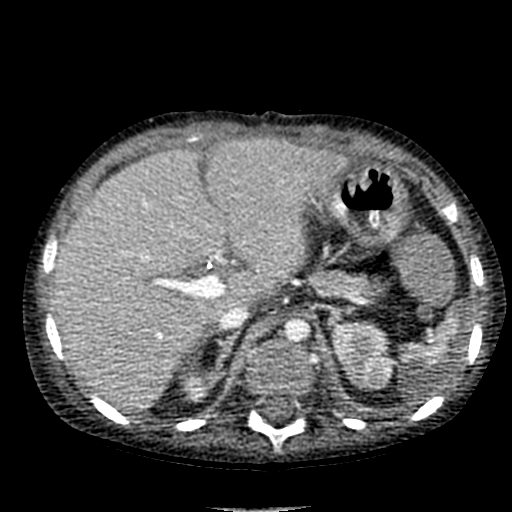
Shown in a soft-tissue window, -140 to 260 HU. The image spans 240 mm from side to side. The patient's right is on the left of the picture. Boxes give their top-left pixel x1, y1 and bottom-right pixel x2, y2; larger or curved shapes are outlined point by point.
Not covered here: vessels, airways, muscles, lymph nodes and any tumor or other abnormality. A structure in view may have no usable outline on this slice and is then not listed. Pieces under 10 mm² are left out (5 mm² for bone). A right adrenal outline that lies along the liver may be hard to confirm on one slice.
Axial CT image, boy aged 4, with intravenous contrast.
On this slice:
Vertebral canal at x1=264 y1=394 x2=294 y2=421. Liver: outline [242, 138, 278, 140, 321, 150, 342, 157, 345, 163, 305, 203, 305, 250, 298, 268, 271, 289, 222, 311, 177, 366, 152, 406, 139, 412, 119, 409, 87, 384, 72, 361, 58, 329, 54, 285, 66, 237, 94, 191, 130, 164, 165, 150, 187, 149, 203, 153, 218, 144]; area 104.2 cm². Spleen: outline [468, 294, 473, 302, 471, 326, 455, 371, 445, 385, 430, 397, 413, 402, 403, 400, 397, 385, 400, 346, 408, 342, 423, 343, 432, 338, 447, 310]; area 9.9 cm². Stomach at outline [363, 161, 379, 162, 390, 167, 401, 180, 410, 200, 411, 214, 407, 226, 395, 239, 381, 245, 368, 245, 356, 240, 336, 220, 328, 200, 323, 196, 346, 168]; area 11.9 cm². Pancreas: x1=307 y1=270 x2=387 y2=298; x1=416 y1=306 x2=434 y2=322; area 4.2 cm². The large bowel is at outline [415, 231, 428, 231, 440, 236, 453, 257, 456, 274, 455, 287, 451, 297, 442, 305, 427, 305, 411, 296, 402, 285, 400, 272, 392, 263, 392, 245]; area 8.2 cm². Right adrenal: x1=215 y1=338 x2=233 y2=371. The left adrenal is at x1=321 y1=304 x2=352 y2=325. The right kidney is at x1=179 y1=367 x2=214 y2=401; area 2.1 cm². Left kidney at outline [349, 321, 365, 321, 375, 324, 387, 337, 392, 375, 389, 382, 380, 389, 360, 390, 346, 378, 340, 367, 334, 352, 332, 335, 339, 324]; area 7.4 cm². Bone: x1=43 y1=242 x2=56 y2=271; x1=46 y1=317 x2=63 y2=358; x1=92 y1=396 x2=127 y2=423; x1=178 y1=419 x2=204 y2=431; outline [252, 412, 256, 413, 264, 423, 276, 430, 282, 429, 293, 424, 297, 420, 303, 421, 303, 429, 299, 433, 289, 435, 286, 437, 281, 443, 280, 450, 277, 451, 275, 450, 271, 439, 266, 434, 253, 429, 249, 425, 250, 414]; x1=344 y1=418 x2=363 y2=429; x1=412 y1=397 x2=442 y2=419; x1=443 y1=204 x2=457 y2=221; x1=468 y1=325 x2=481 y2=362; x1=470 y1=258 x2=483 y2=285. The body surface (skin) is at outline [192, 110, 339, 114, 371, 120, 416, 142, 455, 180, 478, 213, 494, 246, 507, 291, 507, 305, 481, 375, 449, 420, 418, 437, 366, 453, 293, 463, 236, 464, 171, 457, 128, 447, 84, 433, 69, 425, 52, 409, 34, 379, 22, 320, 24, 276, 38, 227, 64, 183, 103, 142, 152, 116].